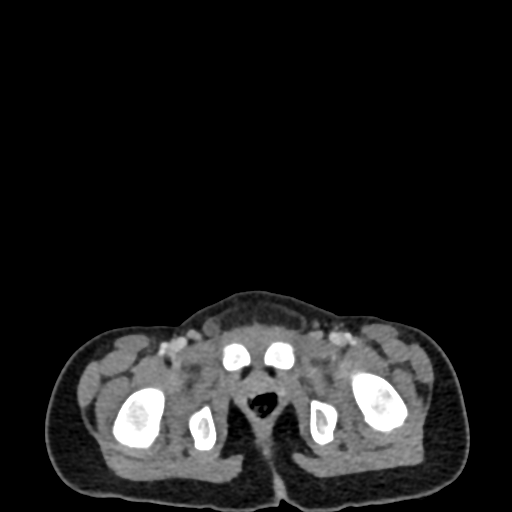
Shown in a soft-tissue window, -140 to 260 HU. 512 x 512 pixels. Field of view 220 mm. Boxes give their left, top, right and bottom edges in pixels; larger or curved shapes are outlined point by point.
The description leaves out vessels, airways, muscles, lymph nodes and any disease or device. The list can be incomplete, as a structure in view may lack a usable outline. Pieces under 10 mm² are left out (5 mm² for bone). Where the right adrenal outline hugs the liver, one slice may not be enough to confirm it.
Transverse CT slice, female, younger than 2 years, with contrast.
On this slice:
The rectum is at left=243, top=387, right=281, bottom=433. Upper right femur at left=112, top=388, right=164, bottom=448. Upper left femur: left=351, top=371, right=407, bottom=431. Remaining bones at left=189, top=406, right=215, bottom=450; left=223, top=343, right=250, bottom=370; left=264, top=342, right=294, bottom=369; left=310, top=400, right=336, bottom=444. Body surface (skin): outline (252, 290) (291, 296) (341, 314) (400, 322) (432, 338) (455, 371) (467, 413) (469, 447) (459, 474) (446, 487) (431, 495) (381, 505) (350, 506) (338, 511) (302, 511) (285, 501) (276, 507) (258, 511) (174, 507) (108, 496) (92, 497) (67, 485) (48, 455) (44, 426) (50, 395) (68, 359) (87, 341) (109, 330) (126, 326) (173, 327) (223, 298).